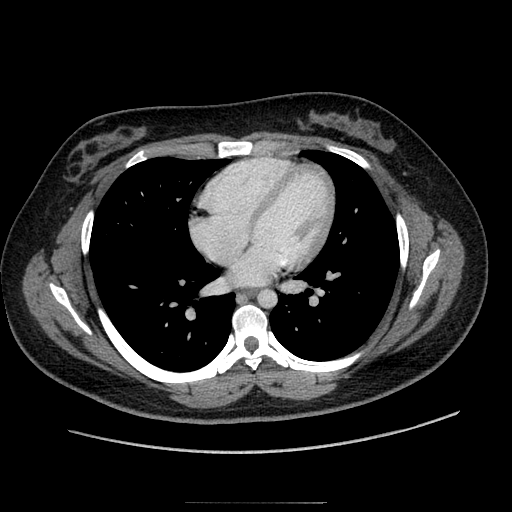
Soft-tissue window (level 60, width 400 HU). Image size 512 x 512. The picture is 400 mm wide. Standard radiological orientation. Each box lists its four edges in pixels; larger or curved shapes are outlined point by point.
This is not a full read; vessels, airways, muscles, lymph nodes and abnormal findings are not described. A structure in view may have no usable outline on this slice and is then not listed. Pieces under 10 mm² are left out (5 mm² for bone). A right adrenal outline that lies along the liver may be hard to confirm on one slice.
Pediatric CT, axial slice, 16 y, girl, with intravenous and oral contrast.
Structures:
Vertebral canal: left=245, top=337, right=257, bottom=350. Right lung: outline (153, 158) (225, 161) (195, 190) (187, 208) (187, 232) (193, 247) (218, 273) (201, 286) (191, 300) (232, 294) (234, 304) (230, 327) (227, 340) (216, 355) (204, 365) (188, 371) (166, 369) (152, 363) (122, 336) (100, 298) (90, 263) (92, 228) (102, 199) (121, 174) with a hole (182, 278) (186, 281) (183, 287) (177, 284) with a hole (128, 283) (134, 283) (139, 288) (132, 290) (127, 286) with a hole (170, 301) (176, 301) (178, 306) (169, 308) (167, 304) with a hole (190, 304) (196, 309) (196, 318) (192, 322) (183, 315) (185, 307) with a hole (190, 330) (192, 336) (187, 342) (185, 336). Left lung at outline (305, 150) (337, 154) (364, 171) (393, 219) (399, 249) (393, 289) (374, 329) (348, 353) (320, 361) (305, 359) (286, 348) (276, 338) (270, 324) (270, 315) (281, 296) (310, 290) (307, 304) (314, 308) (326, 294) (321, 286) (310, 284) (299, 274) (315, 260) (328, 239) (336, 213) (336, 186) (328, 170) (304, 155) with a hole (345, 235) (348, 240) (342, 244) (341, 240) with a hole (327, 269) (342, 274) (327, 282) (324, 279). Heart at outline (254, 155) (283, 155) (309, 160) (323, 168) (333, 184) (333, 216) (323, 245) (302, 270) (286, 277) (255, 277) (232, 271) (202, 254) (190, 236) (189, 213) (200, 186) (227, 164). Esophagus: left=242, top=288, right=258, bottom=297. Right breast at outline (150, 107) (189, 108) (195, 115) (195, 125) (180, 135) (151, 141) (127, 151) (99, 169) (65, 199) (54, 201) (44, 194) (43, 177) (48, 165) (81, 125) (104, 114). Left breast at outline (306, 92) (351, 94) (381, 106) (416, 134) (420, 145) (418, 158) (408, 166) (395, 165) (357, 145) (285, 129) (267, 120) (264, 107) (270, 99). Bone: outline (50, 284) (53, 284) (63, 289) (67, 296) (70, 306) (79, 319) (89, 329) (91, 332) (90, 333) (84, 330) (77, 323) (70, 311) (56, 299) (52, 292); outline (90, 212) (93, 215) (91, 231) (89, 235) (88, 247) (84, 252) (82, 250) (81, 230) (83, 222); outline (248, 305) (263, 313) (266, 320) (265, 330) (271, 332) (285, 349) (298, 358) (311, 362) (329, 362) (357, 356) (345, 367) (328, 372) (296, 370) (288, 364) (284, 366) (278, 363) (266, 354) (259, 356) (261, 360) (253, 369) (246, 363) (247, 358) (241, 356) (223, 372) (217, 371) (212, 377) (191, 382) (163, 382) (142, 373) (119, 352) (104, 329) (99, 313) (103, 312) (123, 340) (148, 363) (167, 372) (181, 374) (205, 367) (220, 353) (231, 335) (236, 337) (234, 314) (241, 307) with a hole (250, 335) (259, 342) (253, 353) (247, 351) (243, 344); left=126, top=151, right=145, bottom=166; outline (221, 142) (249, 142) (251, 144) (251, 149) (247, 154) (233, 154) (220, 157) (219, 144); outline (331, 146) (334, 148) (342, 148) (354, 152) (359, 155) (367, 163) (367, 165) (362, 166) (351, 159) (331, 150) (329, 148); outline (398, 216) (403, 220) (408, 236) (408, 251) (405, 265) (402, 263) (400, 258) (400, 244) (397, 229); outline (436, 250) (439, 250) (438, 259) (428, 274) (417, 301) (411, 307) (410, 303) (414, 296) (414, 293) (422, 281) (424, 261). Body surface (skin) at outline (298, 92) (349, 94) (386, 109) (431, 148) (467, 194) (477, 212) (487, 244) (487, 286) (471, 328) (450, 356) (414, 383) (357, 407) (283, 421) (214, 425) (176, 423) (132, 415) (66, 387) (35, 366) (21, 350) (10, 326) (1, 291) (0, 255) (19, 211) (65, 140) (89, 120) (120, 110) (227, 104).